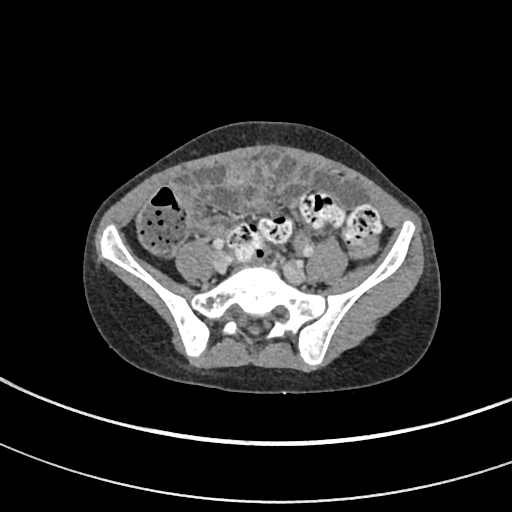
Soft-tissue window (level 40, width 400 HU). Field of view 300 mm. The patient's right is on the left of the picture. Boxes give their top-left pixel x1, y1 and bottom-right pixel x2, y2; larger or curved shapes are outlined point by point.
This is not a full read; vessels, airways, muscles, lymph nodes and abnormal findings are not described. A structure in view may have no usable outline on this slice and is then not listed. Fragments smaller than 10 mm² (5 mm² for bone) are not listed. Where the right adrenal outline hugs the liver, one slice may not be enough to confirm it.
Axial CT image, girl, 9 years old, contrast given.
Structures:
[{"structure": "small bowel", "location": ["outline [268, 150, 285, 152, 312, 166, 360, 182, 369, 200, 349, 207, 330, 191, 309, 187, 298, 196, 294, 205, 239, 219, 222, 236, 192, 231, 190, 208, 170, 178, 184, 170, 248, 159]"], "area": "area 30.4 cm²"},
{"structure": "large bowel", "location": ["outline [162, 184, 169, 184, 172, 187, 189, 213, 189, 235, 172, 257, 159, 257, 147, 251, 141, 245, 135, 229, 137, 213, 153, 190]", "outline [282, 213, 288, 214, 293, 222, 291, 235, 286, 243, 273, 245, 270, 248, 268, 257, 259, 261, 240, 261, 233, 255, 226, 244, 226, 236, 232, 227, 241, 222, 256, 222, 265, 216]", "outline [310, 190, 320, 190, 331, 194, 348, 210, 362, 204, 370, 204, 375, 207, 381, 216, 383, 225, 378, 236, 377, 253, 365, 259, 355, 260, 348, 253, 340, 234, 335, 229, 328, 232, 317, 232, 307, 228, 302, 222, 298, 204, 303, 194]"], "area": "area 30.1 cm²"},
{"structure": "bone", "location": ["outline [112, 225, 134, 261, 162, 287, 183, 298, 193, 314, 207, 328, 208, 336, 205, 347, 198, 355, 189, 355, 187, 353, 174, 317, 159, 294, 144, 280, 102, 255, 102, 236, 105, 229]", "outline [255, 267, 275, 272, 285, 284, 302, 293, 322, 297, 323, 311, 318, 316, 304, 321, 295, 331, 285, 329, 281, 335, 269, 337, 277, 322, 285, 324, 290, 318, 290, 312, 283, 304, 259, 314, 247, 312, 235, 302, 215, 317, 210, 317, 193, 307, 192, 300, 195, 296, 209, 292, 243, 269]", "x1=224 y1=322 x2=235 y2=333", "outline [406, 221, 413, 224, 414, 230, 402, 262, 391, 274, 363, 292, 348, 308, 333, 331, 321, 361, 316, 364, 306, 362, 300, 354, 299, 338, 301, 331, 316, 322, 327, 311, 328, 296, 353, 290, 379, 267, 391, 250]"]},
{"structure": "body surface (skin)", "location": ["outline [255, 120, 304, 124, 344, 140, 372, 162, 425, 215, 439, 269, 440, 312, 426, 351, 400, 376, 373, 387, 337, 394, 231, 393, 147, 373, 116, 353, 99, 332, 88, 308, 83, 282, 86, 237, 99, 207, 128, 180, 189, 140, 220, 126]"]}]